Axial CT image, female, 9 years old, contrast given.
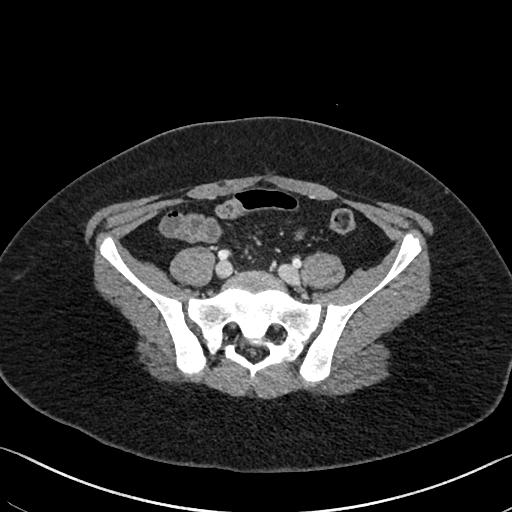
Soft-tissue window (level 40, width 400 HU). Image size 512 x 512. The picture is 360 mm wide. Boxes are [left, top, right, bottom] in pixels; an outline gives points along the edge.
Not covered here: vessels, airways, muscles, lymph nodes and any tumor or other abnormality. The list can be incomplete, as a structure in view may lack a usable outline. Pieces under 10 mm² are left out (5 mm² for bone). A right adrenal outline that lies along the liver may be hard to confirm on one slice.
On this slice:
Large intestine: [158, 210, 221, 243]; [214, 188, 298, 219]; [329, 207, 355, 234]
Small intestine: [293, 227, 306, 241]
Skeleton: outline 107,238 113,241 126,267 144,285 162,296 177,300 181,304 185,324 196,337 205,359 204,365 200,370 188,373 178,366 172,335 158,307 101,253 100,247; outline 229,288 239,288 253,294 279,290 302,304 320,306 317,325 301,342 302,348 293,359 284,357 252,375 247,367 226,356 225,348 231,345 238,355 251,364 263,361 270,354 265,343 280,346 288,337 285,327 277,322 270,323 256,343 253,341 256,338 244,335 237,322 228,321 221,328 219,346 213,352 210,350 202,328 188,314 188,303 190,299 212,298; outline 408,234 417,238 420,246 419,252 400,272 352,312 336,342 329,373 317,381 305,379 300,373 300,368 310,346 322,330 328,306 330,304 346,306 361,299 374,289 388,274 403,239
Outer skin contour: outline 258,116 319,122 382,144 434,176 479,221 511,272 510,384 497,406 484,419 423,449 367,465 313,473 236,473 209,467 165,465 111,447 37,411 1,381 0,254 25,222 73,180 153,136 190,124